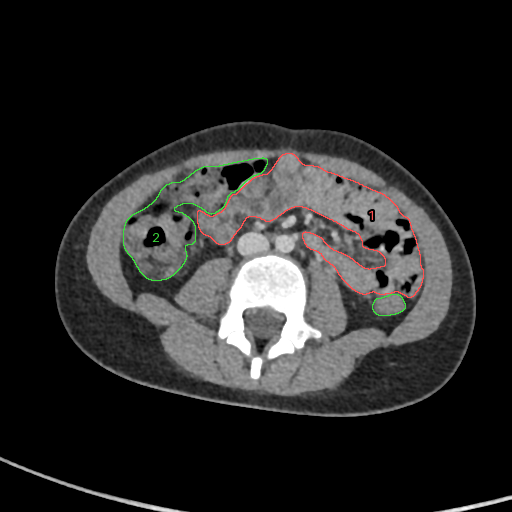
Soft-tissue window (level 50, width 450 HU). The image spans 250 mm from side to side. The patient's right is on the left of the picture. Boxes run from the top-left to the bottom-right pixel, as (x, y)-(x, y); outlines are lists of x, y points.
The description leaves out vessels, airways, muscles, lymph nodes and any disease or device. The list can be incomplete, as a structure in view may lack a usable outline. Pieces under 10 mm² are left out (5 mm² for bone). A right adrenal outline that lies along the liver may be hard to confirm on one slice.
Axial CT, 5 y, girl, contrast given.
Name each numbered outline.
1: small bowel
2: large bowel
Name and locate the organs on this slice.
- Small bowel: outline (285, 153) (294, 154) (305, 165) (318, 166) (384, 194) (409, 219) (423, 269) (421, 285) (413, 296) (407, 297) (397, 291) (362, 294) (352, 289) (320, 253) (306, 246) (302, 233) (310, 232) (321, 237) (331, 248) (365, 268) (383, 266) (384, 257) (376, 250) (363, 247) (354, 231) (305, 207) (292, 207) (270, 221) (249, 216) (225, 244) (216, 243) (200, 231) (198, 210) (210, 216) (220, 212) (232, 194) (252, 178) (266, 174)
- Large bowel: outline (262, 157) (267, 159) (264, 170) (232, 192) (224, 206) (215, 213) (208, 213) (192, 203) (174, 208) (193, 221) (195, 241) (185, 246) (186, 259) (173, 275) (151, 280) (139, 271) (123, 245) (124, 225) (132, 214) (150, 204) (166, 184) (179, 182) (203, 166); (372, 294)-(405, 315)
- Bone: outline (267, 256) (289, 261) (297, 268) (305, 287) (303, 320) (321, 334) (319, 337) (311, 334) (292, 353) (282, 353) (272, 358) (268, 357) (269, 350) (280, 339) (287, 319) (283, 312) (269, 305) (247, 307) (241, 314) (243, 334) (250, 344) (248, 355) (228, 343) (225, 337) (218, 335) (221, 320) (231, 302) (230, 291) (242, 266); (250, 357)-(262, 379)
- Body surface (skin): outline (240, 121) (328, 129) (355, 136) (401, 164) (444, 210) (463, 243) (471, 265) (475, 320) (460, 364) (437, 391) (406, 407) (371, 415) (329, 417) (268, 411) (197, 399) (136, 383) (96, 363) (72, 340) (58, 312) (54, 273) (64, 233) (81, 206) (113, 176) (160, 146) (203, 128)